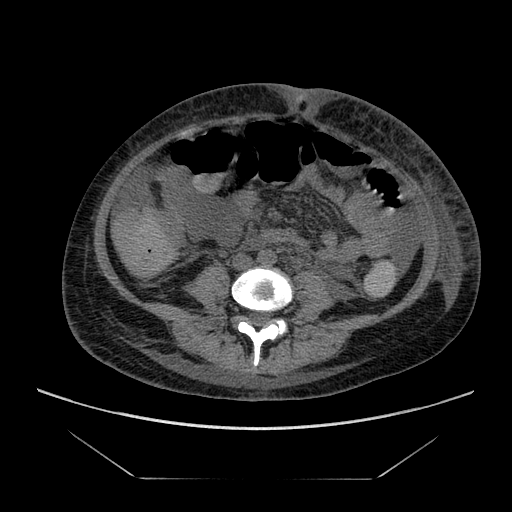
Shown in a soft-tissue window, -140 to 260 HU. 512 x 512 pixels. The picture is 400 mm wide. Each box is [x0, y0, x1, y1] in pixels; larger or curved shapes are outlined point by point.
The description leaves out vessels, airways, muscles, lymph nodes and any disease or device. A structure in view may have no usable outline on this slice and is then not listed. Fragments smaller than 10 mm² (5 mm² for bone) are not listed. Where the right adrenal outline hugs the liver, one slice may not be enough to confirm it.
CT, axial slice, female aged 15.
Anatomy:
Large bowel at outline 135,208 160,209 179,240 180,252 177,259 152,279 141,280 133,277 120,261 110,237 110,225 116,215; outline 229,125 234,127 238,139 238,149 231,167 218,191 210,194 199,191 193,186 191,176 185,169 173,166 165,159 164,151 175,140; [363, 260, 395, 297]. Small bowel at outline 266,118 294,119 325,130 372,155 400,179 409,192 411,205 397,228 394,247 389,254 374,259 363,254 357,261 343,264 316,258 315,253 324,246 322,232 334,230 341,244 360,234 334,202 308,186 297,192 287,192 275,184 262,184 257,187 261,201 253,215 245,215 237,208 238,183 234,167 244,143 244,126 253,120; [250, 228, 309, 247]. Bone at [232, 268, 291, 310]; outline 280,320 285,325 284,330 272,339 268,338 261,343 259,347 259,358 257,363 255,363 254,343 246,333 239,330 238,325 241,322 245,322 258,332 271,324 276,324. Body surface (skin) at outline 256,83 324,88 364,100 414,131 455,181 477,231 481,260 479,286 466,323 431,358 395,375 327,397 232,401 176,393 128,377 93,357 75,338 64,311 62,268 74,217 98,171 133,133 175,104 217,88.